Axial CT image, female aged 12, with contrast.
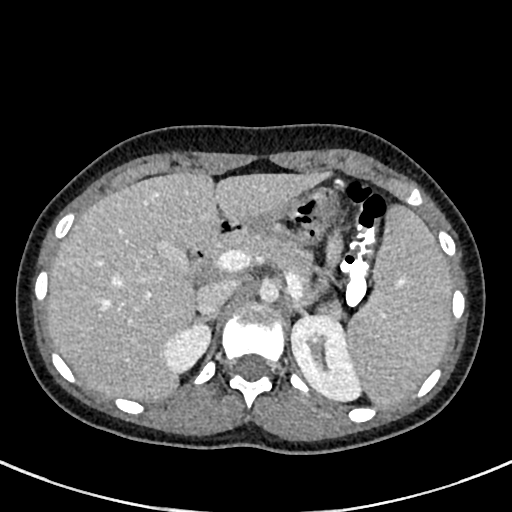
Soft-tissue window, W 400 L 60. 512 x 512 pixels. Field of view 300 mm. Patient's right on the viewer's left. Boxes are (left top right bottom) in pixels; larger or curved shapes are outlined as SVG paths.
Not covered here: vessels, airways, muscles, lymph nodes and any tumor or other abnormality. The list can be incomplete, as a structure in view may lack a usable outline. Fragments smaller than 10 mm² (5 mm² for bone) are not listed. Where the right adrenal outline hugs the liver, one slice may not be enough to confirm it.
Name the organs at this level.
Spinal canal, liver, gallbladder, spleen, stomach, pancreas, duodenum, small intestine, large intestine, right adrenal gland, left adrenal gland, right kidney and left kidney.
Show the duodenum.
Outline M203 240H207L209 242L210 248L198 264L192 281L188 278L191 269L189 250Z.
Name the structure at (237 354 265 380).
Spinal canal.
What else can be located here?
- Liver: outline M181 172L207 174L214 187L221 180L238 175L331 174L261 215L235 225L226 218L222 219L214 233L186 250L159 239L155 244L159 262L188 280L195 291L192 319L166 339L161 352V362L177 377V386L158 401L96 392L78 380L51 343L47 295L52 262L74 221L93 204L132 184Z
- Gallbladder: (156 241 189 275)
- Spleen: outline M392 203L414 212L443 253L452 283L451 328L437 366L413 394L401 403L382 406L372 403L363 388L348 347L346 327L374 289V261L384 232L387 208Z
- Stomach: outline M322 187L335 191L340 199V208L335 220L314 245L296 246L271 233L243 235L218 246L211 244L210 239L221 228L222 221L226 220L231 226H237L268 214L303 194Z
- Pancreas: outline M256 235L275 237L309 253L312 259L311 282L321 291L325 301L334 296L338 299L342 311L341 319L329 314L317 313L315 303H306L303 285L296 273L278 272L260 255L248 249H227L215 259L217 265L223 270H244L245 273L240 277L217 279L202 285L196 283L198 268L212 249Z
- Small intestine: outline M334 227L341 229L344 237V247L337 264L331 289L329 292L324 293L314 279L318 267L324 262L325 259L328 232Z
- Large intestine: outline M351 180H361L375 186L386 199L380 237L370 270V288L364 300L355 308H351L344 301L337 288L340 260L351 227V210L345 193L346 183Z
- Right adrenal gland: (193 315 216 325)
- Left adrenal gland: (291 298 309 316)
- Right kidney: (163 323 210 373)
- Left kidney: outline M315 315L334 319L343 330L347 350L361 387L359 395L354 399L339 401L322 395L307 381L298 367L291 346L292 328L299 319Z
- Skeleton: (36 273 47 298); (52 354 73 381); (56 215 73 237); (116 399 142 413); (196 362 213 383); (223 317 283 361); outline M236 376H239L249 382H255L265 377L270 382L271 387L268 390L260 392L249 405L246 402L242 392L230 384V381Z; (291 375 307 391); (349 408 374 421); (408 190 421 205); (419 370 439 395); (440 232 454 254); (452 291 463 316)
- Outer skin contour: outline M311 123L352 126L387 140L438 184L465 220L483 270L485 311L475 357L450 401L429 420L400 435L357 449L314 455H291L253 447L192 449L133 441L91 427L57 405L41 387L28 364L16 319V282L22 253L36 220L48 203L101 154L149 130L189 124L279 126Z